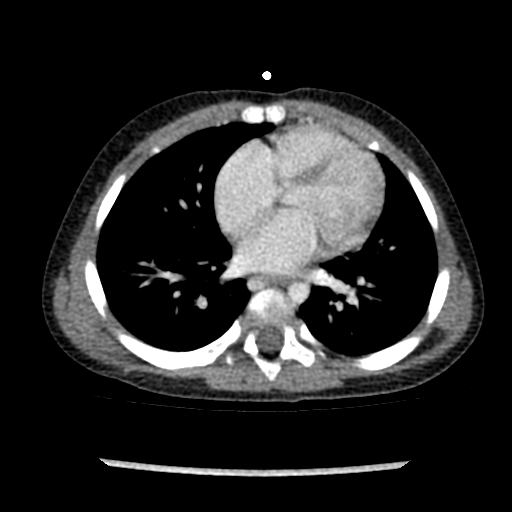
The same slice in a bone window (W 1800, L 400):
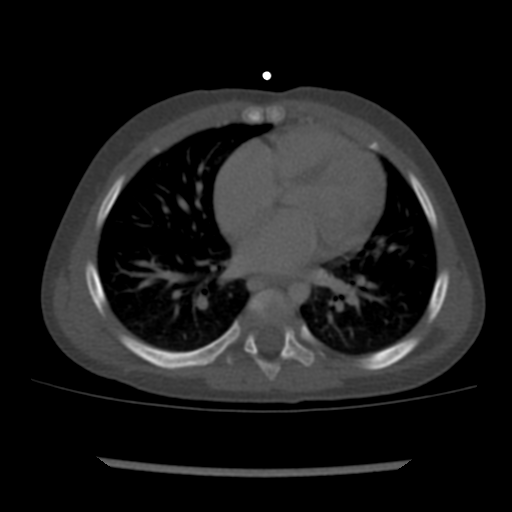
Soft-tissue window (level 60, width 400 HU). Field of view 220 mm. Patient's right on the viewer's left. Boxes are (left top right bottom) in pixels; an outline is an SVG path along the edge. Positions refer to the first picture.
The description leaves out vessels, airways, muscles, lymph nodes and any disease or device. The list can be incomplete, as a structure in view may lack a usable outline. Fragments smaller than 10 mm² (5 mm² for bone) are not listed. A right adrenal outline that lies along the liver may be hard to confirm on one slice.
Pediatric CT, axial slice, 2-year-old male, with intravenous and oral contrast.
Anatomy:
Right lung: outline M229 124H269L271 128L239 144L215 174L211 195L213 217L229 246V256L217 262L210 259L195 261L197 266H207L209 273L195 287L191 303L194 310L205 311L208 308V296L201 289L211 280L221 289L239 280L249 295L228 327L202 345L173 349L151 343L131 331L110 306L98 269L102 228L120 193L148 161L188 136Z with a hole M198 180L203 184L200 209L193 203L195 182Z with a hole M152 257L165 269L195 274L196 277L169 287L164 280H159L138 290L137 285L143 279L121 270L149 271L134 262Z with a hole M174 289L183 292L177 301L180 311L175 318V302L171 298Z
Heart: outline M307 123L323 124L375 156L385 182L380 212L366 239L355 249L303 268L245 273L236 263L214 211L213 191L218 170L228 157L251 142Z
Spinal canal: (257 324 283 352)
Esophagus: (264 276 290 288)
Left lung: outline M385 162L395 167L413 191L429 225L435 248V279L423 313L404 335L377 349L347 353L318 338L310 330L300 308L316 300L322 291L328 294L327 306L337 313L350 306L359 314L362 299L380 303L383 300L366 290H374L378 286L363 274L357 273L350 280H345L337 276L334 269L346 265L364 248L384 211L388 184Z with a hole M380 236L386 238L385 245L375 258L371 251Z with a hole M329 309L338 332L327 322L325 314Z
Skeleton: outline M89 261L93 264L97 272L103 291L105 300L103 306V315L99 312L93 302L86 283L85 267Z; outline M122 175L124 176V180L121 187L105 217L100 225L97 226L96 219L101 203L114 182Z; outline M236 321L240 327L237 338L213 361L199 366L176 369L162 368L131 351L123 344L119 337L122 334L147 346L168 352H190L202 348L220 338Z; (227 357 231 363); (243 106 283 121); outline M250 334L253 335L254 342L257 348L256 357L265 362L272 364L276 363L279 365V370L272 379H270L266 375L256 362L254 357L244 349L246 339Z; (249 290 285 316); outline M285 327L291 328L294 332L295 339L303 347L313 353L314 360L310 365L306 366L294 358L284 359L281 357L280 354L285 339Z; (300 324 314 342); outline M413 337L419 339L416 345L407 354L391 365L376 370L365 369L358 365L360 363V360Z; (370 143 377 149); outline M409 172L417 178L429 197L437 220V226L435 228L426 215L422 204L412 186L409 178Z; outline M444 270L447 271L449 276L446 295L437 315L430 322H428L429 305L432 293L440 273Z
Outer skin contour: outline M306 87L345 92L381 107L417 137L437 165L465 224L483 287L481 324L464 353L433 379L405 391L290 404L225 403L161 396L97 374L71 358L47 326L42 308L43 276L52 243L70 201L88 167L107 141L139 113L182 94L218 89Z